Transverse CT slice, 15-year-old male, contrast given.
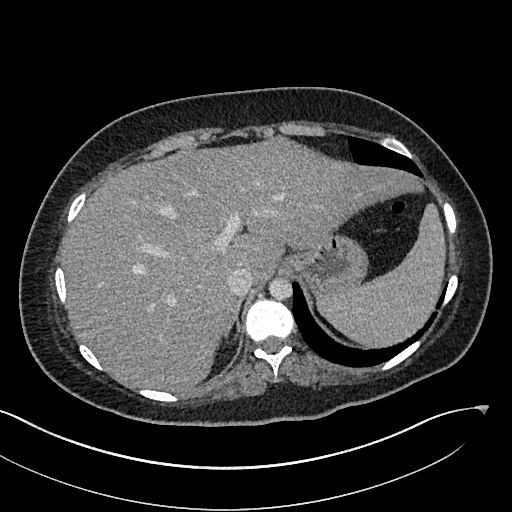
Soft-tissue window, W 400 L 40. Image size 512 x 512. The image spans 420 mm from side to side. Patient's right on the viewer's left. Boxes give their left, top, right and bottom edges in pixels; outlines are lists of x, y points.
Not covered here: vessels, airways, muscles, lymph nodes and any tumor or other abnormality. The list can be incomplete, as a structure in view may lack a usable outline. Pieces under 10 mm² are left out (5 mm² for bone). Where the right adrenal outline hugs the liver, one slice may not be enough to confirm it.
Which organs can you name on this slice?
Liver, right adrenal gland, spinal canal, esophagus, left lung, stomach, spleen and large intestine.
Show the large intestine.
Outline (397, 198) (403, 199) (406, 202) (405, 210) (399, 215) (394, 214) (390, 209) (391, 203).
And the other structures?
- Liver: outline (278, 137) (290, 138) (345, 162) (408, 172) (422, 180) (424, 189) (393, 195) (357, 210) (311, 248) (287, 250) (273, 271) (263, 279) (256, 278) (245, 267) (233, 268) (226, 278) (235, 298) (231, 319) (217, 345) (209, 371) (191, 389) (168, 393) (132, 388) (119, 382) (77, 338) (70, 324) (62, 253) (76, 216) (107, 178) (130, 166) (185, 150) (239, 145)
- Right adrenal gland: outline (240, 298) (242, 299) (242, 303) (237, 316) (237, 320) (239, 322) (239, 333) (236, 337) (237, 323) (235, 321) (227, 336) (225, 337) (225, 334) (233, 319)
- Spinal canal: outline (271, 336) (279, 338) (282, 341) (282, 344) (273, 351) (267, 350) (261, 346) (262, 342) (266, 338)
- Esophagus: left=285, top=254, right=298, bottom=267
- Left lung: outline (295, 286) (298, 286) (301, 291) (307, 309) (315, 323) (340, 346) (358, 350) (381, 350) (383, 348) (399, 346) (411, 338) (415, 338) (392, 357) (373, 365) (345, 365) (331, 361) (317, 353) (302, 336) (294, 317); outline (351, 137) (378, 144) (392, 152) (396, 152) (408, 158) (417, 167) (419, 173) (416, 174) (405, 169) (401, 169) (399, 167) (391, 167) (388, 165) (368, 165) (366, 163) (359, 163) (355, 161) (352, 155) (352, 150) (350, 148) (349, 138)
- Stomach: outline (334, 231) (355, 240) (362, 247) (368, 258) (367, 272) (356, 287) (333, 295) (315, 297) (304, 276) (296, 269) (300, 263) (298, 253) (312, 249)
- Spleen: outline (428, 203) (437, 206) (445, 237) (444, 273) (437, 302) (423, 325) (402, 341) (377, 348) (361, 345) (331, 325) (317, 310) (316, 301) (353, 290) (396, 268) (417, 238)
- Bones: outline (58, 269) (62, 271) (64, 276) (65, 297) (63, 301) (60, 298) (56, 287) (55, 275); outline (81, 195) (84, 196) (82, 206) (75, 216) (72, 219) (68, 220) (69, 211) (74, 200); outline (82, 345) (84, 345) (93, 354) (101, 368) (100, 369) (91, 364) (82, 355) (80, 351) (80, 346); outline (142, 390) (165, 392) (174, 397) (175, 400) (163, 401) (152, 399) (143, 395) (140, 392); outline (264, 300) (278, 302) (283, 305) (290, 313) (293, 323) (289, 332) (284, 337) (270, 334) (262, 339) (256, 340) (248, 333) (246, 329) (248, 311) (255, 303); outline (285, 346) (290, 347) (291, 351) (281, 359) (277, 366) (276, 374) (274, 373) (272, 365) (267, 360) (257, 357) (254, 353) (259, 348) (268, 355) (275, 355) (279, 353); outline (415, 342) (418, 342) (419, 344) (408, 356) (386, 369) (383, 368) (390, 360); outline (387, 138) (391, 138) (399, 142) (406, 149) (410, 156) (401, 153) (394, 148) (386, 145) (385, 140); outline (445, 204) (449, 205) (453, 211) (455, 218) (455, 228) (453, 231) (450, 230) (446, 220) (444, 212); outline (452, 276) (455, 276) (457, 284) (453, 294) (445, 302) (448, 283)
- Skin surface: outline (283, 86) (337, 88) (377, 100) (403, 114) (427, 133) (459, 171) (483, 213) (492, 258) (487, 305) (468, 349) (449, 367) (394, 393) (302, 421) (220, 427) (159, 425) (101, 409) (64, 390) (42, 370) (32, 355) (24, 336) (18, 302) (20, 267) (30, 229) (46, 193) (64, 165) (103, 127) (141, 108) (190, 96)